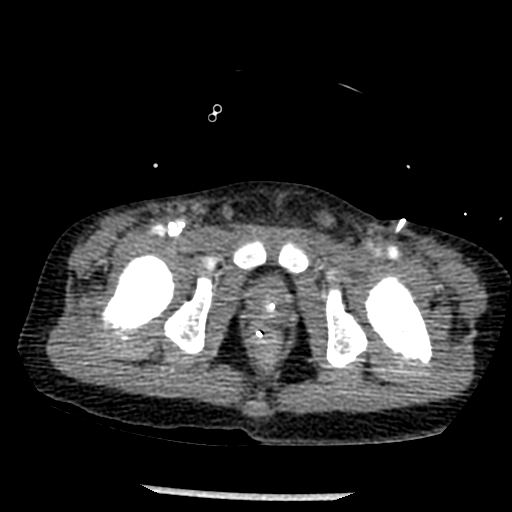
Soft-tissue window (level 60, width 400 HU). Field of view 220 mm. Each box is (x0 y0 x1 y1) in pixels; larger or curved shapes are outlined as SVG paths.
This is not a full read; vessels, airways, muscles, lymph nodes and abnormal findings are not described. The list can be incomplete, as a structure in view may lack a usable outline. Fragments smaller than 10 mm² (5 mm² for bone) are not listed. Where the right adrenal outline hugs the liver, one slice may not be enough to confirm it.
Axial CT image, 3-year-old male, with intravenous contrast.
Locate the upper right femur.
Outline M142 256L156 257L165 264L172 279L171 298L166 307L155 317L135 327L113 328L102 319L101 314L112 299L124 268L131 261Z.
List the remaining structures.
Bladder: (246 275 288 312)
Rectum: (247 320 282 374)
Upper left femur: outline M392 276L408 290L422 318L431 349L430 358L426 363L418 358H405L400 352H393L368 320L365 303L370 290L382 279Z
Remaining bones: outline M202 277L207 278L212 286L210 306L207 311L204 326V344L198 352L187 353L165 334L164 325L185 302H189L193 298L198 279Z; (234 241 266 268); (278 243 308 272); (325 290 367 367)
Body surface (skin): outline M260 180L312 186L371 214L415 222L454 234L488 251L510 272V303L488 361L464 403L440 430L421 438L387 443L272 445L230 431L156 429L113 421L60 402L35 383L20 350L21 330L47 256L70 226L90 214L129 202Z